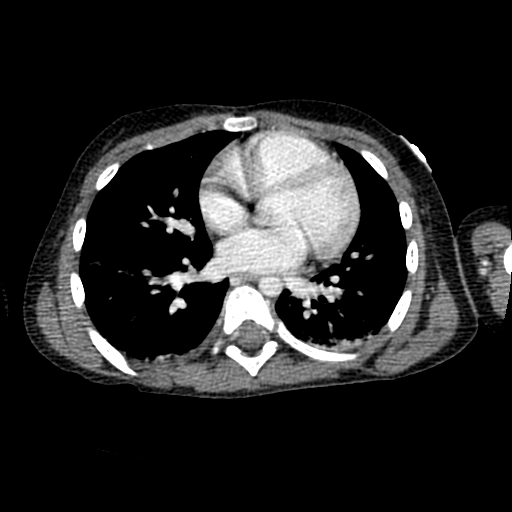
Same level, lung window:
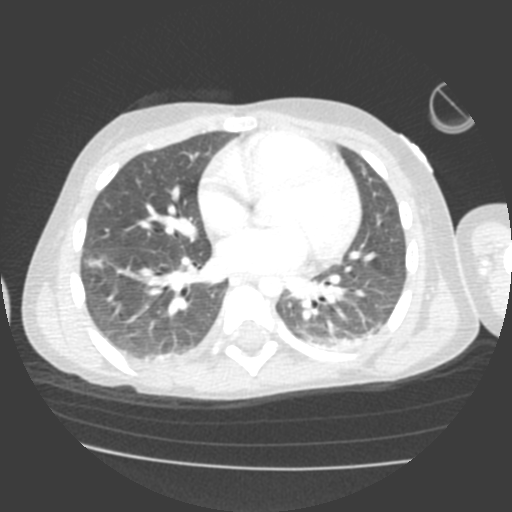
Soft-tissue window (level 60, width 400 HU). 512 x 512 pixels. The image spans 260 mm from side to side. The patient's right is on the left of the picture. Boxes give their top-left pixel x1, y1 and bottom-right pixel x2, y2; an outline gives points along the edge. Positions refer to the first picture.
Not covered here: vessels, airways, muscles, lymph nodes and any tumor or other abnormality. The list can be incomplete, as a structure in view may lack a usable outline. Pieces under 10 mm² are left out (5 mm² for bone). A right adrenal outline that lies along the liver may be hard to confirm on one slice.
Axial CT image, 5 y, girl, IV contrast given.
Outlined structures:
| Label | Position |
|---|---|
| Spinal canal | x1=238 y1=322 x2=263 y2=349 |
| Right lung | outline [207, 132, 229, 132, 233, 135, 213, 154, 197, 186, 197, 206, 211, 245, 209, 258, 197, 267, 184, 255, 176, 269, 161, 275, 156, 275, 148, 267, 141, 268, 138, 273, 128, 267, 116, 271, 146, 284, 150, 296, 160, 294, 164, 287, 171, 290, 173, 297, 167, 306, 170, 317, 188, 307, 181, 290, 189, 289, 192, 284, 212, 286, 225, 281, 227, 286, 221, 306, 197, 344, 139, 356, 114, 344, 88, 311, 80, 275, 88, 215, 98, 194, 132, 158] with a hole [176, 185, 180, 195, 174, 200, 170, 192] with a hole [148, 203, 161, 215, 167, 213, 169, 205, 173, 205, 176, 216, 191, 217, 198, 229, 196, 238, 191, 242, 176, 231, 167, 234, 164, 226, 155, 221, 149, 229, 141, 227, 138, 222, 148, 215, 145, 207] with a hole [89, 259, 101, 259, 102, 266, 89, 266] |
| Left lung | outline [341, 146, 358, 154, 385, 182, 395, 199, 405, 240, 405, 280, 385, 322, 377, 323, 364, 333, 347, 332, 339, 336, 337, 327, 329, 319, 324, 336, 312, 334, 303, 327, 294, 332, 276, 310, 281, 298, 297, 300, 305, 321, 319, 313, 315, 302, 322, 301, 325, 305, 345, 299, 346, 289, 339, 285, 340, 276, 337, 273, 324, 275, 332, 266, 342, 262, 362, 218, 358, 187, 340, 154] with a hole [354, 249, 361, 255, 352, 260, 348, 253] |
| Heart | outline [270, 130, 298, 134, 329, 151, 345, 169, 356, 197, 357, 219, 346, 246, 327, 261, 303, 271, 251, 273, 227, 262, 212, 242, 200, 201, 200, 185, 214, 159, 234, 142] |
| Esophagus | x1=242 y1=274 x2=255 y2=283 |
| Bones | x1=70 y1=274 x2=84 y2=306; x1=72 y1=219 x2=85 y2=250; outline [91, 331, 96, 332, 114, 348, 122, 356, 125, 364, 134, 373, 132, 374, 124, 372, 108, 360, 93, 343, 90, 337]; x1=96 y1=164 x2=117 y2=188; x1=224 y1=116 x2=257 y2=131; x1=224 y1=286 x2=274 y2=333; outline [269, 341, 274, 341, 277, 344, 275, 350, 259, 367, 255, 375, 250, 374, 242, 365, 229, 356, 226, 352, 226, 349, 229, 346, 233, 345, 240, 351, 240, 353, 243, 356, 248, 358, 254, 358, 262, 352, 264, 345]; outline [279, 322, 294, 338, 309, 346, 316, 347, 327, 352, 350, 355, 352, 357, 344, 360, 321, 360, 314, 358, 297, 349, 280, 336, 277, 331, 279, 327]; x1=362 y1=151 x2=387 y2=177; outline [406, 291, 410, 292, 411, 299, 403, 319, 400, 324, 393, 330, 390, 327, 389, 320, 396, 305]; x1=400 y1=202 x2=412 y2=227; x1=406 y1=241 x2=418 y2=272; x1=503 y1=245 x2=511 y2=273 |
| Skin surface | outline [290, 98, 350, 106, 396, 132, 429, 168, 445, 205, 455, 216, 464, 216, 488, 206, 510, 214, 510, 304, 501, 320, 478, 333, 446, 361, 418, 373, 383, 381, 296, 389, 237, 399, 164, 395, 126, 385, 97, 383, 49, 361, 34, 346, 26, 330, 22, 313, 24, 288, 34, 254, 66, 181, 92, 139, 118, 118, 148, 108, 171, 104, 238, 106] |